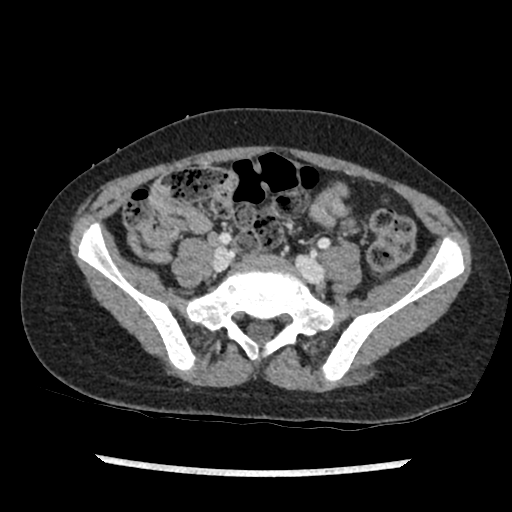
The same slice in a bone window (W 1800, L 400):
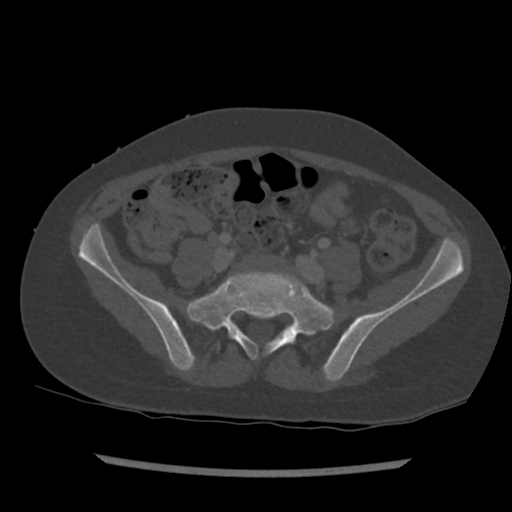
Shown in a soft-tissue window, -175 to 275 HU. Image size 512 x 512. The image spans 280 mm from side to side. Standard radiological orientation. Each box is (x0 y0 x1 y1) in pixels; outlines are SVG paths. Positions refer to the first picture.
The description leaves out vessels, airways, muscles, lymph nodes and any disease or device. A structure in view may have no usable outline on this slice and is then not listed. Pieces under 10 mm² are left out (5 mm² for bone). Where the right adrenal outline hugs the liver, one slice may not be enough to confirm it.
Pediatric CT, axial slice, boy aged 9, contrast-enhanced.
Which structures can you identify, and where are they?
- Small intestine: outline M188 166H219L231 171L236 176L229 197L233 206L245 203L260 207L285 192L317 190L332 176H339L353 189L360 222L344 231H336L305 221L288 229L284 241L277 248L241 256L234 246L236 226L229 220L215 218L213 228L205 233H182L168 260L146 261L127 244L121 218L122 205L134 189L153 182L168 170Z
- Large intestine: outline M268 150H274L294 160L316 167L320 172L319 183L313 189L294 188L271 195L260 205L246 201L234 204L232 195L238 184V176L233 171L231 162Z; outline M384 193L396 196L409 211L418 228V240L413 256L405 264L387 274L378 275L368 267L366 251L377 236L369 225V219L372 212L380 205V197Z
- Bones: outline M95 223L99 225L107 252L122 277L140 293L167 306L194 356L190 368L180 369L172 363L158 329L137 301L78 256L79 245L85 231Z; outline M254 271L279 272L297 279L315 299L333 311L332 324L327 329L318 327L310 335L300 332L292 343L266 353V344L291 324L293 318L286 312L262 318L236 311L230 319L256 344L257 356L253 359L229 336L226 327L212 330L189 317L186 308L190 302L210 294L230 276Z; outline M445 238H449L459 247L464 266L463 271L407 303L381 321L362 342L342 376L335 380L326 378L323 366L350 324L358 316L388 308L409 293L430 267Z
- Skin surface: outline M227 108L315 110L359 121L406 151L456 190L482 216L510 265V298L487 363L464 400L412 421L388 425L140 412L111 407L86 397L59 381L41 363L24 330L20 292L28 249L48 206L72 180L120 148L182 118Z